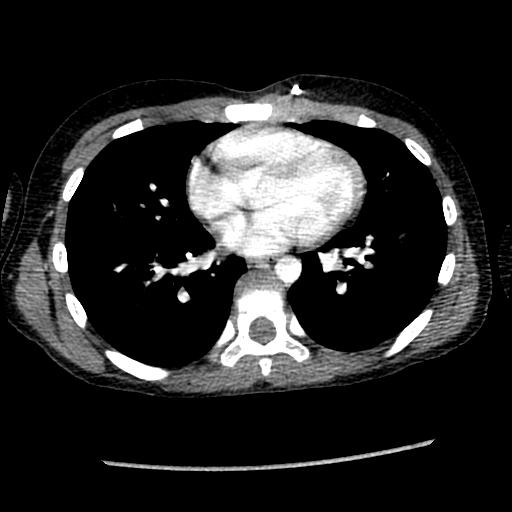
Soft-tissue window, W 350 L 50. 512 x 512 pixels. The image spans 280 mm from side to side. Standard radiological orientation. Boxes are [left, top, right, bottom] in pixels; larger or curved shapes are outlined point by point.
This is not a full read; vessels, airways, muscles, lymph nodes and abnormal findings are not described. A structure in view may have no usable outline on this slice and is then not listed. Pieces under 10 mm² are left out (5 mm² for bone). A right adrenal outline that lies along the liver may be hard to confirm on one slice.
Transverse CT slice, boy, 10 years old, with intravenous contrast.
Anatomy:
- Right lung: outline 179,122 231,126 191,157 184,177 187,207 212,239 212,245 196,254 188,250 183,259 170,266 154,258 148,263 150,277 142,282 143,288 169,276 171,284 176,286 177,301 185,304 191,296 178,282 180,278 222,265 232,257 241,258 245,270 235,280 229,313 212,345 191,361 164,366 127,355 96,329 72,285 66,225 71,199 86,170 110,143 148,128 with a hole 160,196 169,200 168,208 157,202 with a hole 120,262 131,265 117,274 112,268; about 83.5 cm² on this slice
- Heart: outline 254,124 283,126 316,137 348,154 360,167 364,177 360,205 349,222 327,241 311,248 276,255 245,256 221,245 190,209 186,181 196,155 220,136; about 54.7 cm² on this slice
- Esophagus: [247, 257, 274, 269]
- Spinal canal: outline 258,318 267,319 272,323 275,329 275,335 272,339 265,342 260,342 254,340 250,336 250,324 252,321
- Left lung: outline 316,120 390,134 425,166 441,199 446,232 445,252 426,304 399,331 360,349 334,349 318,342 302,326 288,298 290,288 302,275 302,257 307,253 313,255 324,273 340,272 345,276 335,280 335,292 342,296 348,290 347,280 355,267 346,260 351,259 357,265 373,270 375,266 367,257 379,253 374,247 375,237 370,233 358,245 344,246 341,243 362,211 368,181 361,165 349,151 300,128; about 60.2 cm² on this slice
- Skeleton: outline 57,244 61,244 65,249 67,265 64,271 58,270 53,263 53,249; [63, 169, 82, 200]; outline 69,294 72,295 78,301 85,313 86,318 83,326 80,326 75,321 68,309 66,298; outline 110,352 119,353 141,364 158,369 163,372 164,375 156,379 140,378 116,365 108,356; [113, 120, 142, 137]; outline 228,321 231,322 233,327 233,334 218,349 215,356 213,356 222,340; outline 262,291 272,293 279,298 280,310 285,315 286,332 307,350 308,355 298,361 284,351 270,352 266,355 248,353 228,366 222,362 221,357 238,336 237,319 242,311 241,303 249,294 257,294 with a hole 264,315 273,322 276,328 276,337 262,345 253,341 249,337 248,331 251,321 257,316; outline 241,104 258,104 260,106 268,104 271,108 271,111 266,118 260,115 255,119 238,119 233,121 226,114 225,110 230,105; [259, 357, 271, 374]; [290, 316, 301, 334]; [358, 115, 374, 126]; outline 426,311 430,312 430,317 419,333 403,347 398,350 392,351 393,346 404,329; [406, 139, 430, 164]; [439, 254, 454, 283]; [443, 197, 456, 224]
- Outer skin contour: outline 300,74 356,78 395,90 428,113 455,148 475,190 489,235 498,239 510,233 511,240 510,283 497,288 484,321 471,338 439,357 359,383 277,393 174,398 87,383 60,367 14,327 1,298 1,212 13,186 30,171 50,136 71,113 102,92 141,80 200,80 250,90